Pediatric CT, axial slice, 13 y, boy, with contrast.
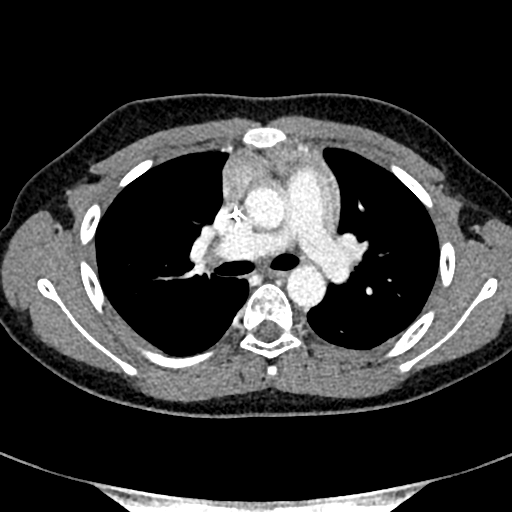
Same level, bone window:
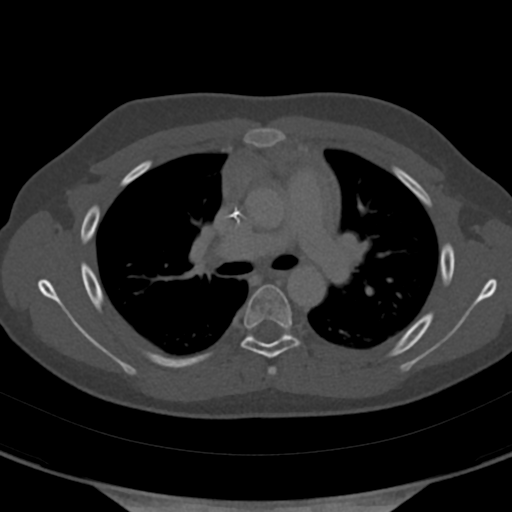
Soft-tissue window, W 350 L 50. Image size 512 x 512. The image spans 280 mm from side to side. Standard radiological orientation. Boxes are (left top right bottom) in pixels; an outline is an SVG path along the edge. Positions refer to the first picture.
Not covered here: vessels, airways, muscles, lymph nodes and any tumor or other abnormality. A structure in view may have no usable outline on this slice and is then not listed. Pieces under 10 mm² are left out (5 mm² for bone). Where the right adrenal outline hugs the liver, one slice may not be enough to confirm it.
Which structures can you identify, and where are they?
Right lung: outline M189 154L226 155L219 171L221 202L210 221L202 222L192 217L189 220L198 228L187 254L191 268L179 275H157L149 280L167 282L204 275L208 280L213 275L234 278L246 282L247 296L216 341L200 351L177 355L141 335L112 304L100 278L96 233L112 203L129 184L149 170Z; (217 262 252 275)
Thymus: outline M289 142L312 144L321 151V156L335 177L339 189V221L336 220L330 182L326 173L317 165L298 164L282 178L260 177L248 187L241 198L224 196L223 169L237 148L267 149Z
Spinal canal: (254 320 281 342)
Esophagus: (264 268 288 279)
Left lung: outline M328 149L351 152L392 174L420 202L437 238V270L419 312L405 327L365 349L332 343L321 337L308 321V313L323 301L329 286L346 284L358 271L371 245L368 237L361 239L353 231L340 229L342 195L336 175L325 157Z with a hole M366 285L374 290L371 296L364 291Z
Bones: outline M43 278L51 283L61 302L77 323L111 354L134 368L136 371L135 373L130 374L126 372L116 361L94 345L73 324L67 314L57 302L42 294L38 289L37 283L39 280Z; (80 205 99 243); outline M82 262H84L95 274L101 289L103 300L101 303L100 311L92 303L84 287L81 276Z; (120 160 151 185); outline M145 352L158 354L165 358L171 359L192 358L207 353L210 354L204 359L191 365L183 367H169L152 361Z; outline M266 284L277 287L285 296L291 312V325L288 332L300 342L299 345L290 347L273 357L256 353L240 345L249 334L258 341L268 344L279 339L286 331L275 321L266 317L250 329L244 325L245 309L249 300L261 286Z; (244 128 285 147); outline M430 312H432L433 317L423 335L405 351L397 355H389L406 331L421 317Z; outline M393 166H396L403 170L423 188L431 201L430 206L424 203L395 174L392 170Z; outline M490 278L495 279L497 282L496 289L493 294L488 298H485L478 302L470 310L457 329L437 347L419 359L407 370H401L400 366L402 364L412 360L428 350L443 339L453 329L477 297L484 284Z; (440 243 455 285)
Skin surface: outline M200 92L248 97H281L312 92L356 94L404 108L430 124L462 156L510 192V355L440 391L393 407L341 415L246 416L237 419L180 417L114 403L71 385L31 357L1 330L0 325V229L20 191L41 168L113 110L135 100Z